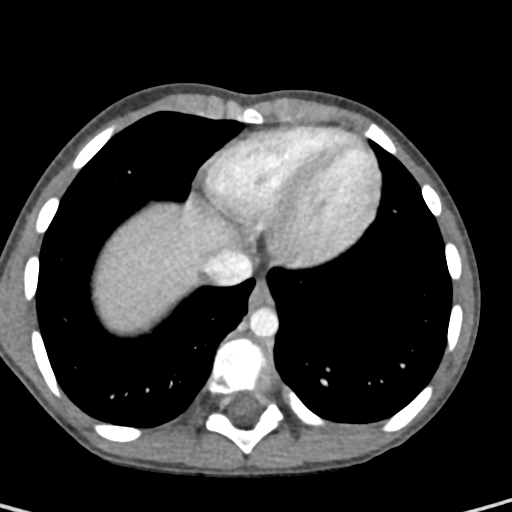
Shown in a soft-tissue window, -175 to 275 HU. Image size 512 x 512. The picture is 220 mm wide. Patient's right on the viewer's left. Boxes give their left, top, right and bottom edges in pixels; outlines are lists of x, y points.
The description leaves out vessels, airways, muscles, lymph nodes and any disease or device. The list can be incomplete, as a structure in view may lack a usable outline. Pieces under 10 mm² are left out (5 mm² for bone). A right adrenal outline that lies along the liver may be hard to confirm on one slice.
Axial CT image, 6 y, boy, with contrast.
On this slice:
Spinal canal at left=228, top=393, right=261, bottom=422. The right lung is at outline (157, 112) (176, 112) (208, 120) (232, 120) (241, 128) (197, 166) (183, 198) (152, 197) (144, 200) (102, 239) (85, 281) (87, 305) (97, 327) (114, 340) (143, 340) (153, 336) (201, 288) (231, 288) (247, 280) (251, 280) (253, 286) (247, 296) (247, 310) (219, 340) (209, 374) (187, 406) (174, 417) (156, 425) (123, 425) (99, 419) (77, 405) (62, 388) (52, 368) (40, 328) (36, 300) (40, 253) (60, 203) (82, 169) (117, 134). Left lung: outline (375, 144) (410, 174) (437, 225) (451, 283) (451, 305) (443, 352) (433, 374) (416, 395) (382, 419) (335, 421) (315, 413) (282, 378) (276, 366) (274, 347) (280, 317) (268, 277) (273, 270) (281, 270) (293, 276) (300, 285) (308, 281) (319, 282) (344, 269) (361, 254) (366, 233) (375, 229) (373, 226) (384, 188) (384, 172) (373, 147). Heart: outline (286, 126) (328, 127) (354, 134) (370, 148) (378, 171) (375, 206) (361, 232) (340, 250) (305, 266) (277, 263) (261, 255) (211, 207) (199, 186) (204, 167) (226, 146) (247, 134). The esophagus is at left=249, top=282, right=269, bottom=306. Liver: outline (195, 198) (200, 198) (241, 240) (242, 245) (209, 255) (199, 269) (198, 283) (145, 329) (135, 332) (112, 329) (104, 321) (94, 294) (95, 275) (106, 245) (125, 224) (151, 206) (185, 206). Bones: left=24, top=257, right=38, bottom=299; outline (34, 332) (37, 332) (39, 334) (43, 343) (45, 353) (55, 379) (55, 384) (59, 393) (58, 395) (56, 395) (50, 389) (38, 367) (32, 348) (32, 334); left=36, top=198, right=57, bottom=232; outline (112, 127) (113, 129) (109, 137) (102, 146) (83, 165) (78, 168) (75, 168) (73, 166) (73, 163) (81, 150) (98, 134); left=96, top=425, right=139, bottom=441; outline (271, 404) (276, 406) (282, 417) (277, 422) (276, 426) (262, 436) (247, 453) (226, 435) (211, 430) (206, 426) (206, 423) (211, 415) (219, 414) (224, 416) (232, 426) (238, 430) (253, 430) (259, 422) (262, 414); left=210, top=339, right=265, bottom=393; left=238, top=109, right=262, bottom=123; left=289, top=392, right=322, bottom=424; left=365, top=124, right=395, bottom=152; outline (428, 387) (431, 389) (431, 394) (428, 400) (423, 407) (404, 426) (393, 431) (388, 431) (384, 429) (387, 423) (397, 413) (407, 406) (423, 390); left=422, top=185, right=441, bottom=215; left=446, top=244, right=461, bottom=278; left=448, top=305, right=462, bottom=349. Skin surface at outline (175, 83) (206, 84) (248, 93) (312, 90) (353, 100) (389, 121) (422, 155) (444, 185) (461, 218) (477, 267) (480, 298) (477, 332) (467, 363) (447, 399) (419, 430) (396, 447) (356, 467) (309, 475) (206, 477) (134, 469) (108, 462) (86, 449) (1, 364) (1, 242) (35, 185) (64, 146) (106, 108) (136, 92).